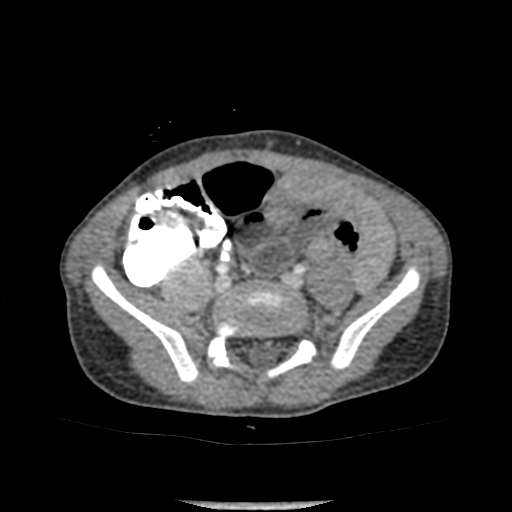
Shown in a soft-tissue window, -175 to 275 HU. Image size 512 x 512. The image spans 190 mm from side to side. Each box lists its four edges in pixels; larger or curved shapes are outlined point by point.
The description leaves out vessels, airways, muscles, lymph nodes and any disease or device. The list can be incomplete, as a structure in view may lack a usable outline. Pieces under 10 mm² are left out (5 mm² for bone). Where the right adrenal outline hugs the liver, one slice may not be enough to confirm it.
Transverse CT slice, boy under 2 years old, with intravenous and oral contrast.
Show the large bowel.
Outline (235, 160) (249, 160) (267, 166) (275, 172) (276, 179) (266, 200) (258, 209) (237, 217) (224, 217) (206, 197) (198, 181) (198, 176) (213, 166).
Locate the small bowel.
Outline (288, 173) (322, 174) (345, 180) (371, 195) (386, 213) (397, 236) (397, 254) (385, 277) (363, 297) (359, 295) (347, 266) (331, 259) (300, 260) (277, 271) (268, 271) (241, 261) (228, 263) (209, 249) (202, 249) (177, 263) (151, 287) (136, 287) (126, 277) (122, 263) (124, 237) (134, 207) (145, 191) (194, 175) (213, 210) (225, 220) (233, 220) (260, 211) (280, 177).
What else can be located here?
- Bone: outline (98, 266) (103, 269) (114, 287) (128, 302) (152, 319) (176, 331) (181, 336) (187, 354) (197, 371) (194, 379) (191, 381) (183, 381) (162, 341) (145, 324) (101, 290) (92, 278) (92, 272); left=208, top=324, right=232, bottom=366; left=269, top=340, right=315, bottom=375; outline (410, 269) (413, 269) (418, 275) (417, 287) (384, 312) (373, 323) (362, 337) (353, 357) (347, 365) (342, 368) (335, 367) (332, 363) (333, 356) (340, 344) (341, 337) (345, 330) (358, 318) (385, 299) (398, 286)
- Body surface (skin): outline (258, 130) (290, 132) (333, 148) (412, 194) (436, 217) (447, 236) (452, 260) (449, 320) (436, 357) (421, 374) (401, 385) (292, 418) (171, 412) (140, 407) (113, 397) (86, 375) (70, 341) (60, 271) (62, 252) (69, 236) (105, 194) (157, 152) (195, 138)